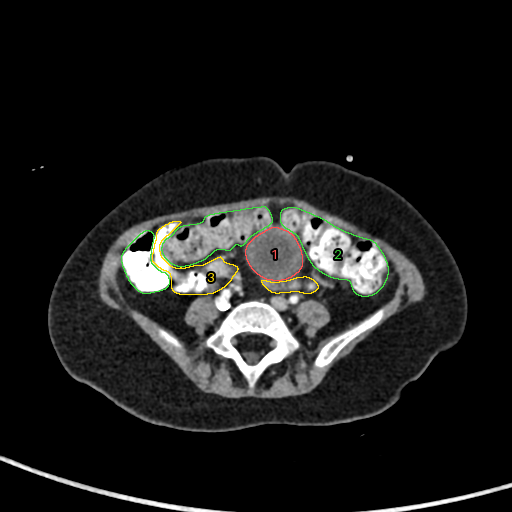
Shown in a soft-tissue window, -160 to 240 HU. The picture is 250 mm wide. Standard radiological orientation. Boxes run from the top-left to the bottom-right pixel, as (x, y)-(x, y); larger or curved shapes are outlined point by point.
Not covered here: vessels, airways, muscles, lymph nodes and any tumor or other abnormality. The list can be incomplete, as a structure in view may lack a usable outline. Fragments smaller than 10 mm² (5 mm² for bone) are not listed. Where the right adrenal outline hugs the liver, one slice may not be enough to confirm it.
Axial CT, 3 y, male, with contrast.
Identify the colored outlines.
1: bladder
2: large bowel
3: small bowel
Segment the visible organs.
[{"structure": "large bowel", "location": ["outline (145, 230) (151, 231) (154, 235) (150, 255) (151, 262) (159, 270) (165, 272) (169, 278) (169, 284) (165, 289) (150, 293) (142, 293) (130, 283) (121, 262) (121, 255) (125, 248)", "outline (261, 206) (269, 210) (272, 222) (252, 235) (243, 245) (236, 244) (230, 250) (217, 249) (205, 259) (185, 266) (174, 265) (164, 257) (161, 250) (162, 243) (178, 227) (199, 223) (209, 214)", "outline (287, 207) (299, 208) (346, 232) (375, 242) (388, 266) (383, 286) (372, 295) (361, 296) (353, 291) (348, 280) (330, 277) (315, 268) (298, 237) (280, 222) (280, 212)"]},
{"structure": "small bowel", "location": ["outline (172, 221) (181, 222) (161, 241) (159, 245) (161, 256) (171, 266) (176, 268) (202, 265) (220, 256) (225, 262) (233, 264) (238, 268) (231, 280) (224, 287) (207, 294) (179, 294) (172, 290) (170, 274) (152, 261) (156, 232) (159, 228)", "(261, 276)-(318, 293)"]},
{"structure": "bladder", "location": ["(245, 227)-(302, 280)"]},
{"structure": "bone", "location": ["(161, 331)-(178, 345)", "outline (246, 303) (262, 303) (272, 308) (297, 343) (296, 348) (281, 360) (268, 364) (257, 376) (251, 387) (235, 360) (218, 353) (207, 343) (220, 329) (227, 317) (237, 307) with a hole (239, 333) (268, 335) (276, 341) (276, 347) (256, 365) (249, 366) (229, 341) (233, 335)", "outline (380, 311) (382, 313) (380, 319) (375, 324) (353, 337) (338, 351) (328, 363) (323, 366) (319, 366) (316, 364) (316, 360) (320, 352) (327, 344) (336, 338) (357, 328)"]},
{"structure": "body surface (skin)", "location": ["outline (241, 156) (262, 156) (288, 165) (314, 159) (347, 164) (383, 182) (407, 199) (436, 230) (453, 256) (467, 301) (463, 331) (380, 413) (333, 425) (273, 424) (222, 432) (181, 430) (131, 415) (78, 381) (61, 363) (49, 334) (48, 307) (58, 275) (83, 237) (116, 205) (156, 176) (195, 160)"]}]